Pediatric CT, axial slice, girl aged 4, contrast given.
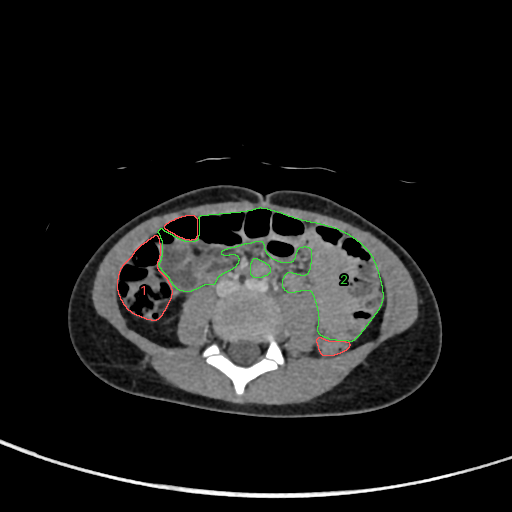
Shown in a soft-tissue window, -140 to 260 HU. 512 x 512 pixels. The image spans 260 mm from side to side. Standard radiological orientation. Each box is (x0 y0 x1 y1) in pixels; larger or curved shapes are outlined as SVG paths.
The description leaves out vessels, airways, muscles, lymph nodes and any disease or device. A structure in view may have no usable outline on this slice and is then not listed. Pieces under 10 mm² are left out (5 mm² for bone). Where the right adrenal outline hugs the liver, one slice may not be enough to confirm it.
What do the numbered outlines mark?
1: large intestine
2: small intestine
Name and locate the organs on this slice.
| Structure | Location |
|---|---|
| Small intestine | outline M259 207L337 228L369 251L379 273L383 298L377 312L354 340L329 339L320 335L317 331L318 311L312 293L309 290L287 292L282 287V279L287 272L301 275L308 272L311 262L308 247H300L291 262L272 259L261 241L225 249L222 254L238 256L236 266L220 275L214 284H205L191 291L177 289L159 267L162 241L157 232L160 228L182 240L194 241L199 234L200 215Z; (250 258 270 277) |
| Large intestine | outline M154 235L158 236L160 243L157 267L167 278L172 294L162 315L156 320H151L136 315L126 308L118 294L117 279L122 265L141 244Z; (164 215 197 240); (316 337 350 355) |
| Skeleton | outline M273 341L279 349L283 362L280 364L278 363L275 369L261 373L248 381L243 387L242 393L240 394L236 392L233 381L221 370L208 363L206 360L209 357L204 355V352L214 345L219 351L218 354L226 358L235 366L249 368L267 358V351Z |
| Outer skin contour | outline M222 185L264 193L296 190L317 194L365 218L410 255L433 292L441 321L437 361L416 390L391 405L363 413L261 417L211 411L134 395L106 383L83 363L70 338L68 307L78 276L91 256L116 230L148 209L192 190Z |